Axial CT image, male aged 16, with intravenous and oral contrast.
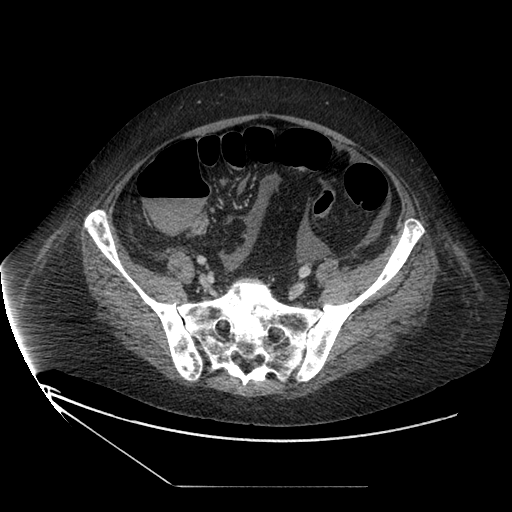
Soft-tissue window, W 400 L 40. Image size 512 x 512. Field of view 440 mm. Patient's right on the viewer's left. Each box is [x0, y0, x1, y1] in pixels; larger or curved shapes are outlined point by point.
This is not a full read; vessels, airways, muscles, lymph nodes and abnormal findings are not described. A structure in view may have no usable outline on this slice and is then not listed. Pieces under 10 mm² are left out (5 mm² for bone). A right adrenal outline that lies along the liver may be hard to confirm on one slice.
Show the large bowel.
Outline 189,137 198,138 199,166 211,191 203,207 190,222 175,235 168,235 156,229 150,221 134,179 163,146; outline 294,125 312,127 329,135 335,145 335,154 330,164 323,170 292,180 280,169 276,161 276,137 281,130; outline 326,189 332,190 335,193 335,200 329,211 324,216 316,218 314,217 311,211 311,202 323,190; outline 361,159 377,165 387,177 390,187 390,194 385,203 378,210 373,212 364,212 354,206 347,197 342,185 342,175 345,168 351,162.
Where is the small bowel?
Outline 204,211 209,221 206,231 198,236 190,235 190,225; outline 252,124 267,124 273,128 274,159 270,164 261,165 251,160 244,169 240,170 232,169 223,160 212,167 207,167 203,164 199,147 204,135 212,133 219,135 228,130 242,132 247,126.
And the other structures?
Bone: outline 96,210 105,213 125,272 152,299 171,304 176,301 177,306 220,298 236,283 259,283 264,284 271,296 284,305 322,312 326,303 336,305 354,300 377,279 401,237 407,218 418,221 424,231 397,273 346,318 324,364 314,376 298,384 292,377 306,356 304,348 300,362 287,378 282,380 275,373 267,372 263,381 249,380 244,385 225,368 211,368 210,357 195,343 195,349 203,359 201,371 196,379 186,379 180,374 158,315 104,255 85,227 85,219 with a hole 219,319 226,319 231,325 231,336 227,341 214,329 with a hole 270,326 283,330 290,339 280,346 270,343 263,337 with a hole 243,344 252,347 255,354 261,353 265,357 265,362 247,375 229,357 235,349 243,357 249,356 251,353
Body surface (skin): outline 251,75 305,78 341,88 380,110 418,148 467,227 509,281 509,295 499,333 487,362 481,368 422,397 372,415 290,431 180,417 81,379 60,373 36,375 32,372 16,342 2,301 1,260 42,221 104,145 143,109 197,82